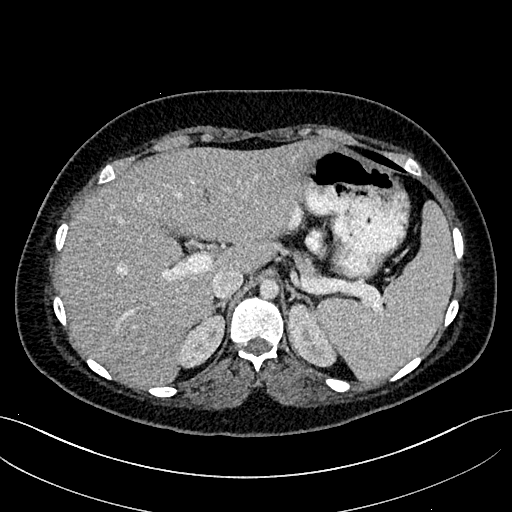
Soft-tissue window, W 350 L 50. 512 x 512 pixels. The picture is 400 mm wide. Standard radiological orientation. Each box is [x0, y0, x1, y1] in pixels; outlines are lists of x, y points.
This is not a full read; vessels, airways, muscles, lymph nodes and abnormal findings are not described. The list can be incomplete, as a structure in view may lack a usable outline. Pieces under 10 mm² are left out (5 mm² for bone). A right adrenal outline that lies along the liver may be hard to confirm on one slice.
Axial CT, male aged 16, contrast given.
Structures:
Spinal canal at outline 255,338 262,338 265,341 266,349 261,353 253,353 248,348 248,344. Left lung at [368, 153, 394, 166]. Liver: outline 310,139 325,139 333,145 318,151 310,159 287,210 274,256 259,269 245,273 234,293 212,299 214,311 193,326 177,346 177,376 164,385 137,387 99,363 72,327 61,279 66,240 91,199 131,167 156,154 189,148 257,151. Spleen at outline 427,201 440,208 451,239 453,275 445,310 434,334 417,354 389,375 364,382 350,368 320,325 316,307 327,299 348,299 369,310 382,312 386,288 420,251 422,213. Stomach: outline 330,148 344,150 398,176 410,202 409,222 402,242 371,275 360,279 345,278 329,269 334,235 327,216 308,214 294,234 284,236 281,233 311,161 318,153. Pancreas: outline 294,251 303,252 310,257 315,272 315,275 313,277 306,277 300,272 293,256. The small intestine is at outline 315,225 323,227 329,234 325,238 325,242 328,246 328,251 326,256 322,260 315,257 304,244 306,234. The right adrenal gland is at [215, 300, 226, 311]. Left adrenal gland at outline 286,285 289,285 296,292 306,296 313,304 313,309 310,308 309,304 306,301 298,296 294,296 292,300 289,301 287,299 291,296 291,292 286,287. The right kidney is at outline 211,315 220,316 224,321 223,334 218,346 200,364 193,367 182,366 178,361 178,350 180,344 191,330 205,318. The left kidney is at outline 293,303 301,303 306,306 325,334 336,355 335,361 332,364 321,366 312,363 305,359 294,346 288,324 288,313 290,306. The skeleton is at outline 57,297 60,299 65,312 64,324 57,317 54,311 53,304 54,300; outline 63,224 67,226 67,232 63,245 58,249 56,245 56,234 58,229; outline 89,359 93,360 104,368 109,374 110,378 100,375 94,371 88,365 87,361; outline 107,166 111,167 114,177 108,181 100,182 100,176; outline 157,387 171,387 175,390 175,392 172,395 161,397 156,396 149,391 151,388; outline 252,298 264,300 272,304 277,309 282,322 281,336 276,344 276,356 265,358 257,370 251,360 241,357 238,352 241,350 259,356 268,352 273,347 273,344 259,335 250,337 245,342 236,342 231,337 232,317 235,309 244,300; outline 328,379 340,380 345,382 349,386 344,391 336,391 326,382 326,380; outline 417,357 420,359 419,363 412,370 394,380 392,379 406,364; outline 409,159 411,159 419,167 419,174 408,171 405,168 406,162; outline 454,300 457,302 457,312 452,320 446,325 446,313 450,304; outline 455,228 460,233 463,244 463,250 459,257 456,255 453,241 453,231. Outer skin contour at outline 203,90 327,90 359,96 412,120 445,151 481,211 491,241 497,278 491,333 481,354 464,371 406,403 331,429 282,437 232,437 185,435 121,419 80,401 36,368 20,339 14,291 22,251 56,177 91,136 127,110 164,96.